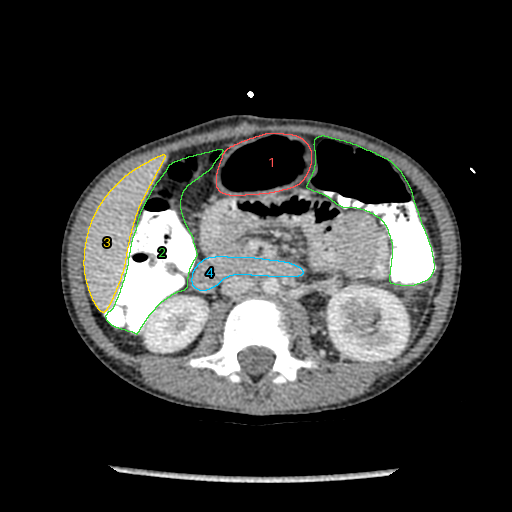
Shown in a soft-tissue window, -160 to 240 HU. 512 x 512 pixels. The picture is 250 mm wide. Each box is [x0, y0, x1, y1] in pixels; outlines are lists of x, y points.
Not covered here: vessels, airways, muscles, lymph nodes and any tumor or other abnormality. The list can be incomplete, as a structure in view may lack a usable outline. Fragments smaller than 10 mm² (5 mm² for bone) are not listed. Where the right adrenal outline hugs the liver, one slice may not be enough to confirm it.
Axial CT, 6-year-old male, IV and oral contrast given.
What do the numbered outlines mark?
1: stomach
2: large bowel
3: liver
4: duodenum
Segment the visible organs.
- Liver: outline 162,154 165,157 135,216 120,281 109,306 102,312 92,300 84,274 84,248 91,220 104,197 125,175
- Large bowel: outline 216,149 223,151 208,171 186,187 180,200 181,212 197,253 189,269 187,287 162,301 137,334 111,325 105,315 113,307 120,291 138,217 151,190 172,162; outline 321,135 375,152 401,171 411,189 431,246 434,269 427,280 414,285 390,283 392,243 384,223 368,211 342,207 306,187 315,164 314,139
- Right kidney: outline 176,296 197,296 205,301 208,306 205,323 198,333 183,347 174,351 153,352 144,344 143,332 146,324 160,306
- Duodenum: outline 215,256 254,257 284,261 300,267 303,273 298,276 234,274 224,278 217,285 209,289 199,290 195,288 191,281 194,268 203,259
- Small bowel: outline 293,191 309,192 344,210 355,210 373,217 385,231 389,245 387,275 383,278 347,276 332,268 314,269 309,262 308,237 294,226 266,225 247,230 228,251 207,252 201,247 200,222 206,209 214,202
- Stomach: outline 265,133 296,135 308,144 311,164 304,179 293,187 269,193 229,195 220,192 216,187 216,173 224,151 234,144
- Left kidney: outline 352,286 382,287 393,292 402,302 409,319 409,333 405,347 397,357 386,361 356,359 343,354 333,344 326,329 326,312 333,298
- Bone: outline 252,299 274,304 279,313 277,327 287,337 289,355 296,360 312,363 309,367 300,366 295,371 293,380 286,379 279,383 274,381 282,374 273,369 276,360 275,352 264,345 253,344 242,348 236,354 239,370 227,375 219,374 210,367 190,364 191,360 211,356 222,348 225,326 231,311 242,302; [232, 375, 237, 380]
- Body surface (skin): outline 238,114 313,120 374,138 422,167 437,183 453,211 461,244 461,275 449,322 429,354 410,373 366,401 322,413 277,417 250,417 179,405 151,395 111,371 90,350 70,318 62,291 60,256 66,225 86,187 109,164 139,146 209,120